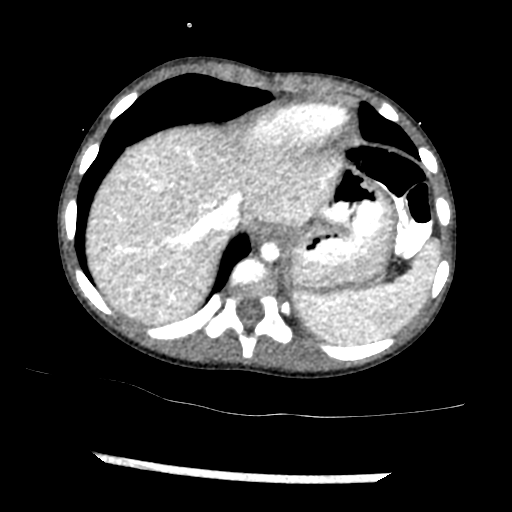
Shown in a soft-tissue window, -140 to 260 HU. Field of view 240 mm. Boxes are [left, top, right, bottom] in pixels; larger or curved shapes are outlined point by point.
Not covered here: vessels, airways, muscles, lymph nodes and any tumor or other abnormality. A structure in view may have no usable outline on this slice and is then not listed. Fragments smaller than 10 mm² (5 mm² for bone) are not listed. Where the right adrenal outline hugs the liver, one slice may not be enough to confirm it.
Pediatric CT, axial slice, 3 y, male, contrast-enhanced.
On this slice:
- Right lung: outline 187,74 254,88 267,93 268,99 224,119 199,119 166,125 124,145 91,194 83,224 82,258 77,248 78,195 110,127 147,92 167,80; outline 243,236 247,239 249,249 229,268 225,280 218,287 217,282 218,277 220,275 220,271 222,269 222,264 224,262 224,257 234,241
- Liver: outline 198,125 223,128 238,138 265,145 313,147 330,141 341,152 341,164 325,199 298,227 265,221 247,224 241,207 242,191 238,189 226,195 219,206 203,214 189,229 194,240 212,230 230,233 220,248 205,297 192,313 179,320 141,323 123,315 109,303 92,273 86,249 90,211 104,179 133,146 168,130
- Heart: outline 292,98 322,98 345,104 352,116 352,127 348,136 341,142 327,139 314,145 296,145 254,141 231,131 230,125 236,120 272,102
- Spinal canal: [236, 299, 264, 330]
- Esophagus: [253, 224, 271, 243]
- Stomach: outline 345,165 381,187 395,205 397,224 387,266 378,281 361,287 337,291 313,291 299,287 290,276 292,247 302,227 328,198
- Spleen: outline 434,237 441,247 431,290 420,312 401,330 363,345 340,347 317,338 300,319 292,301 295,287 317,293 340,293 391,280 403,273 426,242
- Large intestine: outline 349,139 374,142 398,150 421,164 427,172 433,197 434,228 408,261 400,259 394,253 399,214 393,198 381,185 343,160 341,146
- Left lung: outline 363,104 369,105 381,117 398,126 413,145 415,149 415,154 412,154 392,143 376,139 370,139 367,137 362,129 361,108
- Bones: [65, 200, 76, 239]; outline 77,270 79,270 95,288 111,313 105,313 97,308 84,294 76,279; [79, 144, 98, 173]; [110, 92, 136, 118]; outline 216,294 219,296 220,306 212,317 215,317 224,309 226,301 229,298 235,300 236,315 242,324 241,334 247,338 255,338 255,344 250,357 243,355 240,335 232,327 226,328 216,337 210,337 206,333 206,322 199,329 172,339 153,338 148,333 148,330 152,328 176,322 195,314; [232, 259, 266, 284]; outline 264,296 271,296 275,299 277,303 278,314 291,332 291,338 289,341 284,343 275,340 267,334 256,335 255,327 263,319 265,315 264,305 261,301 261,299; outline 386,338 389,338 393,341 388,347 376,354 358,360 339,360 331,357 321,347 323,345 330,345 342,348 349,348 362,346; [379, 103, 398, 120]; [419, 148, 437, 172]; [432, 261, 448, 297]; [436, 197, 450, 225]
- Skin surface: outline 191,58 230,60 272,72 313,72 347,78 390,100 421,130 435,150 449,183 455,211 456,252 453,276 443,303 428,327 409,346 366,369 331,377 293,378 241,370 192,368 157,359 135,349 106,330 85,309 66,274 58,227 60,202 74,160 93,126 121,92 159,67